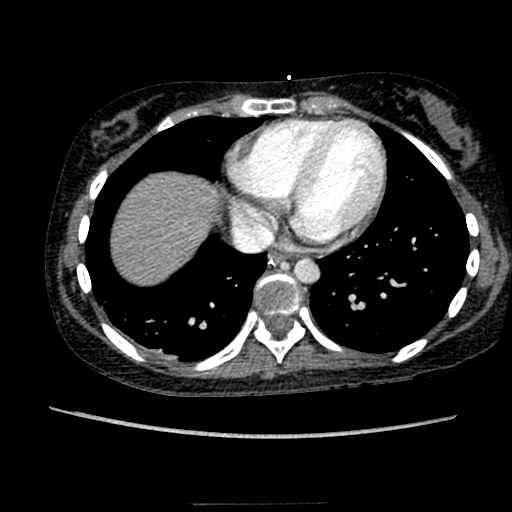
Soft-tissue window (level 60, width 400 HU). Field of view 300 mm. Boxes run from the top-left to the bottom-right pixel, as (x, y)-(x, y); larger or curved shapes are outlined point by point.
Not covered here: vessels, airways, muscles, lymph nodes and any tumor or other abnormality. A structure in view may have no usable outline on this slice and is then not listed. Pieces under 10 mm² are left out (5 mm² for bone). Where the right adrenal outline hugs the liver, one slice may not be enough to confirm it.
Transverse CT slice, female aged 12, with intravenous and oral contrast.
Outlined structures:
Right breast: outline (168, 82) (202, 82) (206, 85) (207, 95) (201, 101) (184, 105) (163, 116) (146, 132) (103, 161) (85, 181) (72, 182) (66, 177) (64, 167) (70, 150) (82, 128) (97, 111) (129, 92)
Right lung: outline (202, 116) (259, 118) (261, 122) (230, 143) (221, 156) (215, 177) (199, 171) (173, 168) (156, 169) (142, 175) (114, 205) (107, 230) (107, 255) (111, 267) (125, 284) (142, 290) (164, 285) (187, 266) (211, 238) (241, 254) (265, 256) (265, 268) (253, 282) (251, 301) (235, 334) (209, 355) (184, 359) (181, 353) (165, 351) (161, 346) (148, 347) (114, 324) (104, 307) (106, 301) (98, 300) (94, 293) (86, 265) (86, 239) (96, 200) (107, 180) (151, 138) with a hole (191, 315) (198, 322) (204, 318) (208, 327) (205, 330) (193, 327) (188, 331) (186, 322)
Liver: outline (161, 171) (197, 175) (215, 182) (224, 213) (220, 226) (211, 230) (189, 261) (163, 282) (144, 287) (130, 283) (115, 268) (110, 256) (110, 229) (128, 192) (148, 175)
Heart: outline (318, 116) (360, 120) (379, 138) (385, 155) (386, 177) (374, 217) (352, 241) (322, 255) (276, 246) (256, 253) (236, 249) (230, 236) (230, 199) (223, 170) (228, 150) (243, 135) (269, 122)
Vertebral canal: outline (276, 314) (287, 316) (292, 322) (290, 330) (285, 335) (276, 336) (272, 334) (266, 327) (266, 318) (268, 316)
Esophagus: (267, 251)-(283, 267)
Left lung: outline (376, 124) (412, 144) (442, 176) (461, 211) (467, 230) (465, 270) (444, 313) (421, 335) (387, 351) (365, 351) (336, 341) (320, 326) (310, 306) (312, 291) (322, 276) (319, 261) (355, 243) (373, 224) (382, 205) (390, 165) (386, 146) (374, 128) with a hole (413, 235) (418, 237) (418, 248) (414, 252) (409, 243) with a hole (384, 271) (389, 275) (381, 283) (374, 279) with a hole (390, 275) (408, 284) (399, 290) (392, 288) (387, 283) with a hole (351, 292) (366, 301) (362, 312) (353, 312) (349, 308) (347, 295)
Left breast: outline (372, 72) (422, 78) (459, 101) (491, 156) (499, 184) (496, 202) (483, 200) (448, 160) (415, 131) (343, 99) (332, 91) (328, 83) (338, 76)
Bone: (77, 264)-(91, 291); (78, 216)-(89, 242); (90, 171)-(106, 198); outline (104, 324) (109, 326) (131, 344) (135, 352) (141, 359) (137, 360) (133, 358) (116, 346) (106, 335) (103, 328); (158, 117)-(173, 129); outline (251, 312) (254, 312) (257, 318) (245, 337) (239, 351) (233, 357) (212, 368) (205, 370) (198, 369) (198, 366) (202, 362) (219, 353) (237, 337) (243, 329) (247, 321) (248, 315); outline (250, 99) (266, 101) (292, 99) (295, 101) (296, 108) (294, 111) (291, 112) (288, 111) (277, 113) (274, 111) (269, 111) (254, 115) (246, 113) (242, 109) (243, 103) (246, 100); outline (260, 321) (264, 324) (265, 329) (270, 334) (269, 338) (273, 341) (282, 341) (286, 339) (288, 333) (294, 327) (295, 322) (297, 322) (304, 329) (303, 335) (297, 341) (294, 342) (286, 351) (280, 362) (277, 360) (276, 356) (271, 350) (260, 341) (254, 333) (258, 328) (258, 324); (261, 274)-(290, 283); outline (303, 307) (306, 308) (309, 319) (314, 327) (323, 336) (334, 343) (339, 349) (335, 350) (326, 347) (315, 338) (300, 315) (300, 310); outline (420, 340) (424, 340) (425, 344) (419, 351) (401, 361) (394, 360) (394, 358) (404, 347); outline (406, 134) (415, 138) (433, 151) (444, 164) (450, 177) (447, 178) (405, 135); (449, 288)-(466, 316); (466, 214)-(478, 235); (466, 250)-(479, 275)
Body surface (skin): outline (352, 72) (399, 72) (434, 82) (459, 101) (481, 135) (510, 211) (510, 299) (493, 344) (456, 367) (403, 381) (246, 397) (162, 395) (115, 381) (83, 363) (62, 338) (50, 308) (44, 277) (44, 244) (64, 160) (86, 121) (115, 98) (164, 82) (218, 80) (249, 83)